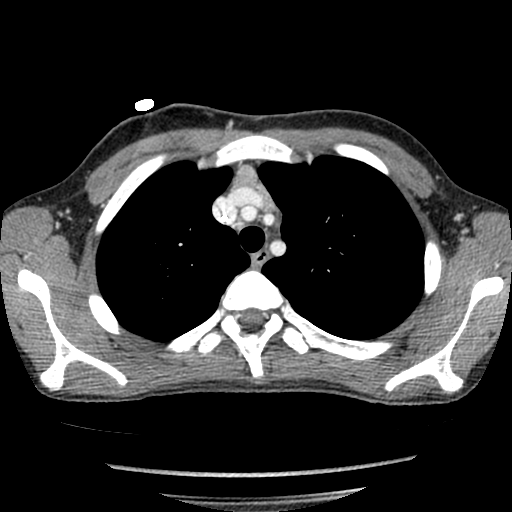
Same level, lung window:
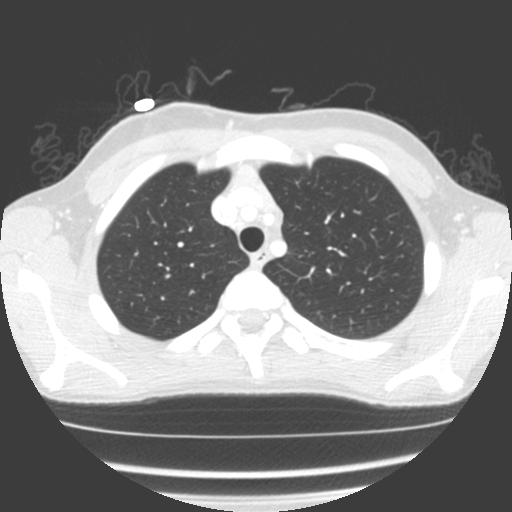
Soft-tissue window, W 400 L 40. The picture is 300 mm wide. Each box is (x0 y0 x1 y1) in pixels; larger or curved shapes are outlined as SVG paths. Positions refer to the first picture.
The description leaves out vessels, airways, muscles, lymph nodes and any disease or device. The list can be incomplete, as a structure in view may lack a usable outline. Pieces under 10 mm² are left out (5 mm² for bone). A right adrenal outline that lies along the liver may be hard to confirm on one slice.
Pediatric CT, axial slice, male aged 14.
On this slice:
- Spinal canal: outline M248 308H256L263 314L265 322L261 327L257 329H244L239 325V316L244 310Z
- Right lung: outline M177 162H190L199 172L219 168L230 171L229 182L211 202V215L239 237V247L248 256L249 264L227 284L215 310L206 319L176 337L159 341L135 333L120 323L100 289L96 257L106 229L128 199L151 176Z
- Left lung: outline M321 156L355 160L386 177L409 207L423 238L421 294L404 318L374 337L350 339L319 327L301 315L262 270L267 262L282 256L288 246L282 237L284 215L260 178L259 170L271 162L309 167Z
- Esophagus: (251 249 269 265)
- Bones: outline M23 269L38 275L47 284L50 295V311L54 323L61 334L77 349L115 368L127 381L124 384L119 383L106 371L80 359L71 360L66 364L63 371L62 383L59 388L49 387L42 381L40 376L54 362L56 345L41 301L33 293L21 289L18 284L17 277Z; outline M91 296H97L104 301L115 318L117 333L108 331L97 322L89 305V299Z; outline M158 157L162 158L161 163L158 167L131 192L106 225L102 229L98 230L96 227L100 216L119 187L135 169L142 164Z; outline M217 311H219L220 313L219 319L189 349L177 351L171 347L170 345L175 339L204 323Z; (198 333 219 352); outline M248 136H264L274 139L285 145L291 150L289 154V161L247 157L230 161L221 165L216 164L218 159L217 153L224 146Z; outline M273 314H276L282 323L279 329L268 338L262 348L260 353L262 374L255 377L250 369L249 363L244 355L240 352L238 345L224 331L221 323L228 315H230L239 326L240 330L238 334L242 338L251 335L259 338L265 331V325Z; outline M249 271L258 272L277 289L282 299V302L278 306L269 307L267 309H261L253 306L244 309H227L224 307L222 302L231 284L237 277Z; outline M286 306L298 316L332 336L367 343L380 342L388 346L373 357L353 359L321 347L310 346L303 335L301 338L307 346V350L300 353L291 347L283 337L288 328H292L299 333L301 332L284 316Z; outline M340 145H351L366 150L378 158L386 167L387 171L383 172L360 159L339 153L336 148Z; outline M496 276L503 281L501 290L496 294L484 296L476 302L469 314L465 327L451 349L449 366L452 373L461 379L460 387L454 390H446L441 386L434 375L428 373L404 380L388 390L386 384L394 376L435 355L445 347L455 335L464 319L474 285L477 281Z; outline M428 244H432L437 249L441 266L440 277L437 282V285L429 293L426 291L425 287L424 259Z
- Skin surface: outline M176 103L247 114L317 109L373 114L415 137L456 183L500 205L510 215V300L491 355L472 389L459 399L435 405H385L308 392L182 393L117 402L63 401L44 394L33 381L20 355L1 300V215L21 198L67 176L107 132L132 113L146 116L161 105Z